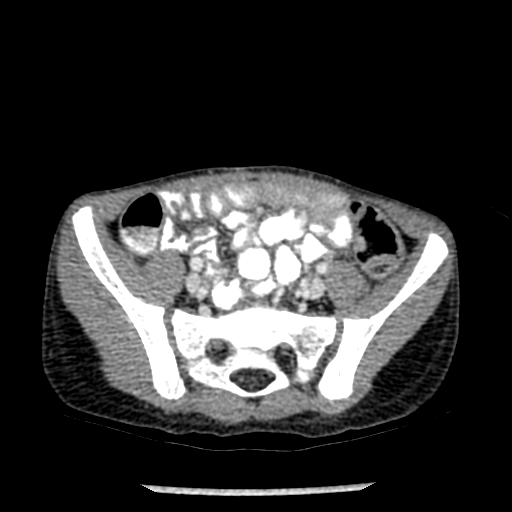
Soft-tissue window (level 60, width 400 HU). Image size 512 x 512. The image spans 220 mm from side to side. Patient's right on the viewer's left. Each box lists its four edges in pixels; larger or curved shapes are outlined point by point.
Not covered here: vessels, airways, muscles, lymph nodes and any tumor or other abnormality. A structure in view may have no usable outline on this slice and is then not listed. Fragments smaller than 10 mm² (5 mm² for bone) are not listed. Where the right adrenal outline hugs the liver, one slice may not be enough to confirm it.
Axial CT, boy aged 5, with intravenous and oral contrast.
Outlined structures:
Large intestine: outline (149, 190) (156, 190) (159, 193) (165, 218) (157, 250) (152, 255) (139, 259) (128, 253) (122, 246) (118, 234) (118, 221) (127, 203) (139, 194); outline (352, 197) (365, 198) (382, 208) (392, 219) (403, 238) (405, 245) (403, 261) (400, 268) (388, 277) (383, 279) (369, 277) (352, 255) (354, 224) (347, 210) (347, 201)
Small intestine: outline (245, 179) (288, 180) (350, 194) (343, 203) (351, 224) (351, 240) (346, 249) (331, 251) (314, 262) (301, 279) (273, 287) (264, 297) (245, 301) (238, 307) (219, 309) (211, 300) (212, 282) (203, 272) (207, 261) (173, 246) (161, 250) (167, 218) (167, 206) (161, 191) (189, 193)
Bones: outline (86, 206) (91, 208) (94, 228) (102, 249) (128, 291) (145, 303) (164, 309) (162, 318) (168, 343) (185, 389) (176, 399) (162, 396) (154, 387) (149, 360) (137, 330) (122, 306) (89, 266) (82, 252) (72, 217); outline (253, 307) (261, 311) (288, 311) (336, 320) (333, 339) (324, 346) (308, 378) (302, 381) (296, 375) (296, 353) (290, 344) (282, 341) (261, 352) (286, 376) (288, 384) (285, 387) (262, 395) (241, 396) (195, 379) (189, 373) (176, 343) (171, 321) (174, 312) (178, 309) (193, 315) (205, 313) (218, 318) with a hole (212, 337) (226, 339) (236, 349) (224, 366) (217, 366) (202, 356) (205, 344) with a hole (248, 366) (265, 367) (276, 375) (276, 379) (263, 390) (245, 392) (228, 376) (234, 369); outline (431, 233) (439, 236) (445, 243) (446, 256) (432, 274) (386, 317) (374, 333) (354, 372) (351, 393) (346, 398) (328, 399) (320, 392) (318, 385) (326, 367) (337, 353) (344, 328) (343, 319) (368, 319) (381, 311) (412, 274)
Skin surface: outline (253, 165) (294, 166) (327, 174) (424, 209) (448, 227) (458, 256) (459, 327) (449, 369) (437, 391) (401, 419) (321, 438) (280, 434) (234, 437) (176, 435) (95, 417) (64, 403) (44, 372) (40, 330) (48, 255) (54, 232) (67, 207) (78, 197) (95, 190) (138, 185) (199, 168)